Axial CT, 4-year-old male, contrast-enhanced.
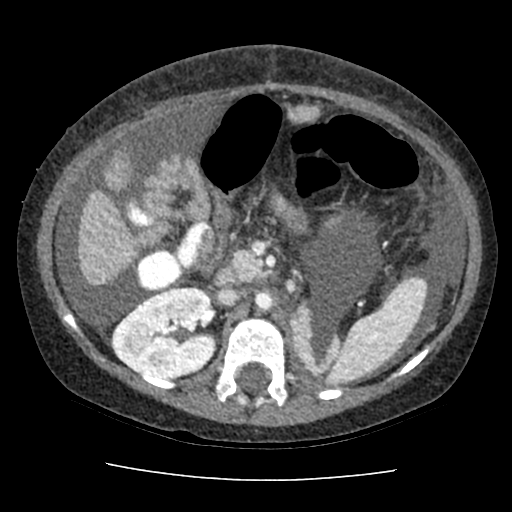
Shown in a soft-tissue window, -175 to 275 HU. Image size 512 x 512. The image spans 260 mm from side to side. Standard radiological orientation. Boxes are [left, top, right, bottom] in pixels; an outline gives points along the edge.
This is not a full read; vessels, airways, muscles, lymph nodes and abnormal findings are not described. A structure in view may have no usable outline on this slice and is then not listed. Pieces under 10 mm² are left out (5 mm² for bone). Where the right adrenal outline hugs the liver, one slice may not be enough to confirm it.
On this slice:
The liver is at outline 97,188 101,189 124,220 135,240 137,254 129,266 113,280 92,285 86,281 79,268 77,227 86,196; [104, 149, 133, 193]. Right kidney at outline 179,287 203,291 210,299 210,305 192,327 173,327 165,333 179,341 197,334 210,335 215,344 210,358 199,369 175,377 158,377 129,367 113,350 111,337 115,327 145,300. Small intestine: outline 175,151 189,154 195,162 209,200 214,245 198,269 166,287 148,291 141,288 135,278 140,249 122,207 127,197 141,184 148,168 163,154; outline 271,186 275,186 293,203 305,210 310,218 313,230 313,233 310,236 304,238 295,238 290,236 269,211 265,204 265,197; [283, 101, 321, 124]. Large intestine: outline 256,90 271,95 282,104 283,128 260,174 236,196 227,249 209,281 206,281 202,274 216,248 217,238 211,197 199,168 199,152 225,109 237,97; outline 340,111 368,116 410,141 420,160 421,172 417,182 408,189 379,191 356,179 346,168 345,178 336,188 305,202 299,201 292,189 288,136 295,128 319,122. Duodenum: [212, 267, 236, 289]. Pancreas at [228, 248, 267, 284]; outline 303,301 308,305 311,315 312,335 310,342 316,363 318,364 325,355 335,333 340,341 339,350 333,362 318,377 313,376 304,367 297,358 293,348 290,315 294,308. Spinal canal at [241, 365, 264, 390]. The stomach is at [321, 210, 349, 230]. Spleen: outline 410,276 425,279 427,292 419,318 406,340 383,364 367,375 347,383 325,385 324,380 338,358 351,326 376,311 389,293. Bones at [64, 314, 75, 327]; [143, 374, 173, 388]; outline 251,319 269,323 277,330 282,339 283,388 286,395 281,405 268,391 272,380 271,370 262,362 255,360 247,361 236,368 233,378 236,390 223,401 219,398 220,393 216,387 222,374 221,369 224,366 230,335 241,322; [238, 397, 245, 404]; [256, 398, 264, 405]; [319, 389, 341, 400]; outline 426,349 426,354 416,365 408,371 401,374 400,373 408,362. Skin surface: outline 258,44 295,46 326,53 377,72 413,93 452,128 472,155 485,182 493,216 497,243 493,290 475,345 458,377 440,397 419,409 367,429 327,439 267,444 212,441 149,427 90,403 61,384 46,364 34,339 20,290 17,235 22,206 38,168 65,131 109,94 156,68 213,50.